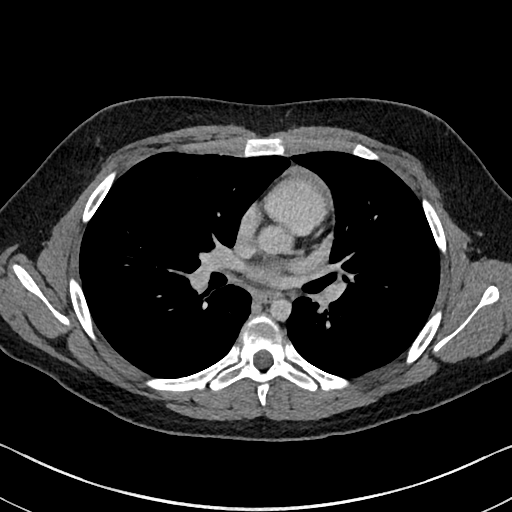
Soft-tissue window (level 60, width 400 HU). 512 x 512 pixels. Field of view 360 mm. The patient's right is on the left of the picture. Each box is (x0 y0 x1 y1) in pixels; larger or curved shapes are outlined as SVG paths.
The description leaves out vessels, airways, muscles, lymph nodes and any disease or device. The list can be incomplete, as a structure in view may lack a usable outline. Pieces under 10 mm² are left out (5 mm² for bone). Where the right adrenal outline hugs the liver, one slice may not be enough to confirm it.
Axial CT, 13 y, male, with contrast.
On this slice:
[{"structure": "right lung", "location": ["outline M164 152L273 158V178L243 212L233 244L225 245L210 231L213 246L208 251L197 253L199 264L192 271L165 268L188 280L191 289L202 296L203 310L207 308L206 299L213 291L211 289L205 294L215 272L225 277V286H237L251 298L249 314L229 350L214 363L180 377L152 375L111 345L92 316L80 276V248L84 233L110 189L132 167Z"]},
{"structure": "heart", "location": ["outline M294 176L314 181L331 208L332 238L327 262L304 277L283 284L261 283L229 269L225 257L234 247L246 212L276 182Z"]},
{"structure": "esophagus", "location": ["outline M239 281H243L254 288L260 290L274 291L276 293V299L270 303L261 302L256 299L246 288L242 286L239 283Z"]},
{"structure": "vertebral canal", "location": ["(254 349 272 368)"]},
{"structure": "thymus", "location": ["outline M296 165L311 171L322 180L329 189L331 194L333 210L328 197L321 186L315 180L303 175H282L290 167Z"]},
{"structure": "left lung", "location": ["outline M315 152H342L378 162L389 169L417 199L437 247V292L417 334L396 357L358 375H337L317 367L298 352L288 336V319L297 298H308L314 302L317 314L329 312L330 304L343 294L349 284L356 283L354 277L359 273L347 271L342 266L356 253L355 249L337 261L330 258L336 239V206L332 190L315 171L294 160L295 156Z with a hole M326 313L330 314L332 324L328 330L324 325Z", "outline M327 274H334L335 277L330 283H328L322 289L314 293H309L303 289L304 285L313 280H317Z"]},
{"structure": "bone", "location": ["outline M14 265L21 267L29 275L48 303L57 312L67 318L69 322L67 324L60 321L54 315L46 303L39 296L30 291L21 282L14 271Z", "outline M72 280L79 286L83 294L89 313L93 337H91L87 333L76 315L70 295V282Z", "outline M111 174H113V179L107 192L92 215L87 220H84L83 213L90 196L95 189Z", "outline M245 332L248 336L253 335L256 338L270 340L273 344H280L284 351L286 345H291L306 362L323 372L343 379L345 385L323 389L314 377L285 354L283 360L296 371L310 378L316 385L313 391L301 387L282 375H276L265 381L245 376L213 390L210 387L211 382L224 371L238 364L242 360L239 354L236 361L222 367L202 388L174 391L157 389L148 384L156 379H178L201 372L224 358L233 347L241 352Z with a hole M262 348L268 350L274 359L273 365L265 374H260L252 362L253 354Z", "(245 138 283 155)", "outline M260 316H264L269 319L277 329H275L271 324L264 321L248 325L253 319Z", "(258 384 268 404)", "(354 145 376 158)", "outline M437 313L440 314V319L435 333L423 351L413 361L409 362L407 360L408 355L413 343L425 325Z", "outline M424 201H426L431 206L441 224L445 237L444 250H442L436 242L424 210Z", "outline M490 286H494L497 288L499 294L498 298L495 301L480 307L464 326L436 351L434 349L435 346L441 340L452 334L468 318L479 304L484 292Z"]},
{"structure": "body surface (skin)", "location": ["outline M151 96H197L244 104L373 98L421 108L447 123L511 196V372L432 409L368 429L303 441H246L173 435L130 423L3 353L0 350L1 205L86 119L112 104Z"]}]